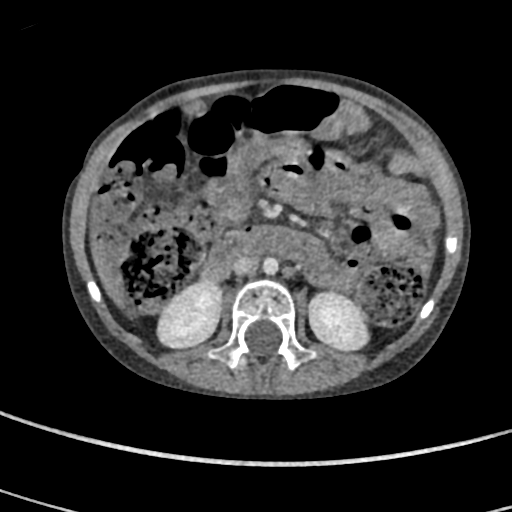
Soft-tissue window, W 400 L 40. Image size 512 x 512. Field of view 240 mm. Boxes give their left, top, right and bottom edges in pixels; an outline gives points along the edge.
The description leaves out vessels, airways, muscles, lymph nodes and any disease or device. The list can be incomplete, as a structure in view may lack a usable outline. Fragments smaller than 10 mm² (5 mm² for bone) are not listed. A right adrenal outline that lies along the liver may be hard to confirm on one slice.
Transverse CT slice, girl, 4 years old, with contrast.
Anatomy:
[{"structure": "spinal canal", "location": ["left=245, top=319, right=281, bottom=354"]},
{"structure": "small intestine", "location": ["outline (291, 136) (307, 136) (322, 141) (330, 149) (343, 150) (357, 163) (372, 160) (386, 177) (418, 182) (429, 191) (439, 209) (441, 223) (428, 278) (411, 261) (388, 259) (366, 268) (359, 276) (354, 292) (345, 293) (314, 285) (289, 258) (255, 253) (239, 256) (231, 264) (228, 277) (220, 282) (200, 278) (216, 242) (217, 193) (220, 184) (231, 177) (231, 155) (235, 147) (250, 137) with a hole (261, 193) (296, 211) (340, 222) (348, 230) (352, 245) (348, 256) (339, 262) (316, 236) (286, 226) (252, 222) (253, 205)"], "area": "about 50.3 cm² on this slice"},
{"structure": "large intestine", "location": ["outline (276, 83) (301, 84) (342, 94) (367, 111) (372, 126) (367, 131) (337, 140) (319, 139) (306, 133) (240, 138) (229, 153) (229, 174) (219, 181) (216, 188) (215, 236) (198, 273) (158, 312) (138, 319) (126, 316) (102, 284) (89, 238) (92, 197) (109, 154) (132, 128) (164, 108) (227, 92) (257, 94)", "outline (393, 261) (409, 262) (422, 272) (425, 278) (425, 294) (411, 319) (400, 325) (383, 326) (369, 321) (354, 300) (363, 274) (379, 263)", "left=387, top=148, right=425, bottom=177"], "area": "about 73.6 cm² on this slice"},
{"structure": "right kidney", "location": ["outline (203, 280) (216, 284) (220, 289) (220, 314) (214, 331) (205, 340) (189, 347) (174, 348) (164, 345) (157, 334) (157, 326) (162, 312) (178, 293) (195, 282)"], "area": "about 7.1 cm² on this slice"},
{"structure": "left kidney", "location": ["outline (327, 290) (342, 294) (359, 311) (369, 335) (367, 342) (362, 347) (352, 351) (342, 351) (327, 345) (313, 332) (308, 320) (308, 305) (316, 294)"], "area": "about 6.0 cm² on this slice"},
{"structure": "skeleton", "location": ["left=88, top=282, right=99, bottom=300", "outline (266, 280) (281, 286) (289, 295) (293, 308) (295, 340) (302, 348) (311, 347) (316, 353) (315, 357) (291, 369) (284, 356) (278, 352) (283, 340) (280, 327) (271, 319) (263, 318) (255, 319) (246, 327) (244, 341) (248, 350) (240, 355) (234, 367) (210, 357) (211, 350) (227, 344) (230, 340) (234, 321) (233, 308) (238, 294) (248, 284)", "left=420, top=301, right=433, bottom=317", "left=446, top=238, right=456, bottom=251"]},
{"structure": "outer skin contour", "location": ["outline (246, 69) (319, 71) (372, 84) (420, 115) (439, 136) (457, 166) (467, 197) (470, 223) (469, 256) (463, 285) (451, 315) (430, 349) (409, 370) (385, 384) (345, 395) (292, 400) (235, 399) (176, 389) (142, 377) (113, 357) (92, 333) (74, 300) (64, 263) (62, 216) (69, 187) (95, 139) (135, 104) (164, 86) (187, 78)"]}]